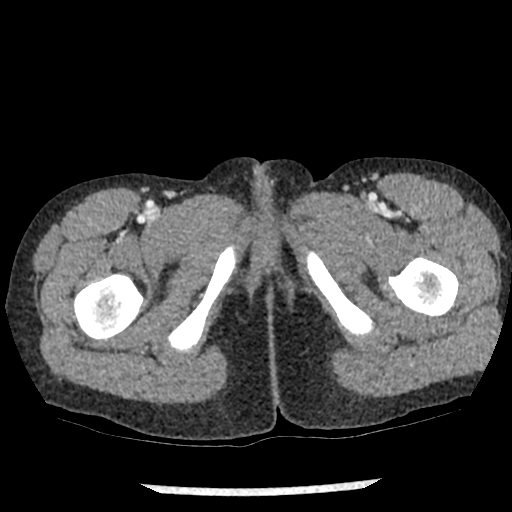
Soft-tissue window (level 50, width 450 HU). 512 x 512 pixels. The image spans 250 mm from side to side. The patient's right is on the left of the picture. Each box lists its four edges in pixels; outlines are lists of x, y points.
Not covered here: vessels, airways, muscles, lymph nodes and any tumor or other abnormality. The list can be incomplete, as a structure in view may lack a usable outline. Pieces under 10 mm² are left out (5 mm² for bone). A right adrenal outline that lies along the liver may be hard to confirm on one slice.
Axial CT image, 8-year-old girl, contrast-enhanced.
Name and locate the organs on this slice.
| Label | Position |
|---|---|
| Right proximal femur | outline (113, 274) (127, 276) (143, 297) (143, 301) (135, 319) (125, 329) (108, 338) (94, 338) (87, 335) (79, 325) (74, 310) (74, 299) (89, 284) |
| Left proximal femur | outline (416, 257) (425, 258) (446, 267) (457, 278) (459, 286) (456, 297) (448, 311) (442, 315) (426, 315) (408, 307) (399, 300) (389, 284) (388, 278) (398, 275) |
| Other bones | outline (230, 246) (234, 253) (234, 267) (208, 310) (199, 339) (186, 350) (180, 350) (173, 347) (168, 339) (169, 335) (203, 299) (203, 295) (211, 279) (219, 255); outline (310, 252) (317, 255) (322, 261) (342, 293) (369, 317) (372, 327) (368, 332) (363, 334) (352, 333) (340, 322) (331, 304) (309, 273) (307, 257) |
| Skin surface | outline (234, 158) (290, 160) (316, 174) (328, 173) (363, 158) (419, 158) (453, 166) (480, 183) (510, 218) (511, 272) (510, 301) (489, 359) (473, 387) (449, 403) (370, 427) (320, 431) (281, 424) (259, 435) (221, 441) (188, 441) (145, 435) (102, 419) (65, 411) (49, 402) (22, 358) (5, 302) (16, 251) (35, 215) (54, 196) (87, 180) (130, 173) (194, 178) |